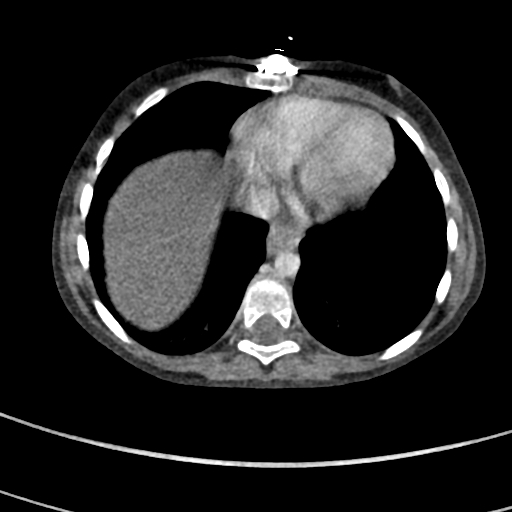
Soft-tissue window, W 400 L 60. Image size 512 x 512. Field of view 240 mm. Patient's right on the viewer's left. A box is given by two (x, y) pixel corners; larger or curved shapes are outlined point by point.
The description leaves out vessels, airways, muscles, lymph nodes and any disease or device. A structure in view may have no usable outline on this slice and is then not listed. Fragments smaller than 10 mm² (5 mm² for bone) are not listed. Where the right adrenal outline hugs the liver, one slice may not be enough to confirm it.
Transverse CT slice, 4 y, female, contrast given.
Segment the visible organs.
Spinal canal at outline (265, 315) (272, 316) (279, 323) (281, 329) (281, 334) (278, 339) (269, 345) (261, 344) (252, 336) (252, 329) (254, 324). The right lung is at outline (199, 82) (263, 90) (266, 95) (234, 119) (222, 147) (181, 145) (155, 153) (129, 167) (109, 192) (101, 210) (96, 230) (100, 275) (96, 278) (90, 265) (86, 221) (98, 177) (114, 146) (129, 128) (165, 98); outline (238, 215) (261, 220) (267, 225) (267, 232) (263, 240) (263, 260) (249, 278) (233, 317) (224, 331) (206, 347) (185, 353) (163, 353) (139, 341) (135, 335) (143, 333) (167, 335) (169, 338) (165, 341) (166, 344) (171, 344) (179, 334) (182, 334) (181, 341) (184, 342) (188, 336) (192, 338) (194, 336) (192, 332) (196, 328) (199, 330) (196, 335) (198, 338) (210, 330) (212, 321) (215, 322) (219, 315) (222, 301) (228, 295) (228, 288) (218, 271) (218, 265) (227, 256) (224, 252) (226, 246) (233, 242) (238, 244) (241, 239) (240, 232) (235, 238) (227, 233) (230, 216). The left lung is at outline (395, 125) (415, 145) (439, 193) (445, 218) (445, 264) (429, 308) (408, 332) (381, 349) (368, 353) (343, 353) (315, 337) (298, 314) (294, 287) (302, 269) (300, 246) (310, 230) (357, 216) (369, 207) (388, 181) (398, 160). Heart: outline (287, 94) (356, 103) (386, 119) (393, 141) (394, 161) (362, 203) (332, 217) (308, 223) (258, 217) (236, 205) (223, 173) (230, 129) (236, 119) (252, 107). Esophagus at (274, 228)-(296, 250). Left nipple region: (387, 74)-(400, 97). The liver is at outline (187, 151) (210, 151) (217, 155) (227, 198) (190, 301) (169, 323) (147, 330) (126, 319) (108, 291) (104, 257) (106, 214) (114, 194) (139, 168) (164, 156). The bones are at (77, 235)-(88, 268); (80, 184)-(92, 217); outline (95, 301) (98, 301) (118, 323) (128, 341) (124, 341) (117, 336) (104, 322) (98, 313) (94, 302); (95, 139)-(112, 173); (136, 89)-(165, 114); outline (242, 340) (248, 340) (257, 345) (263, 346) (275, 345) (289, 340) (294, 342) (299, 348) (297, 351) (279, 355) (265, 364) (256, 356) (243, 351) (238, 347) (239, 342); outline (266, 279) (276, 282) (282, 286) (287, 293) (291, 309) (287, 327) (284, 327) (271, 312) (263, 313) (249, 327) (245, 325) (243, 304) (247, 292) (256, 282); outline (255, 73) (262, 75) (272, 74) (275, 76) (285, 74) (290, 77) (291, 84) (285, 89) (279, 91) (273, 91) (270, 88) (252, 86) (247, 83) (247, 77) (249, 74); (382, 330)-(420, 358); outline (398, 117) (407, 122) (418, 134) (424, 147) (423, 151) (401, 126) (397, 119); (434, 169)-(450, 203); (436, 271)-(450, 302); (447, 219)-(457, 250). The skin surface is at outline (197, 55) (242, 58) (286, 55) (354, 62) (394, 77) (428, 107) (445, 132) (471, 189) (485, 251) (485, 271) (479, 294) (461, 323) (445, 340) (396, 369) (354, 383) (301, 389) (214, 388) (173, 383) (151, 375) (104, 346) (78, 323) (62, 300) (52, 265) (54, 218) (68, 171) (102, 112) (126, 85) (156, 66).